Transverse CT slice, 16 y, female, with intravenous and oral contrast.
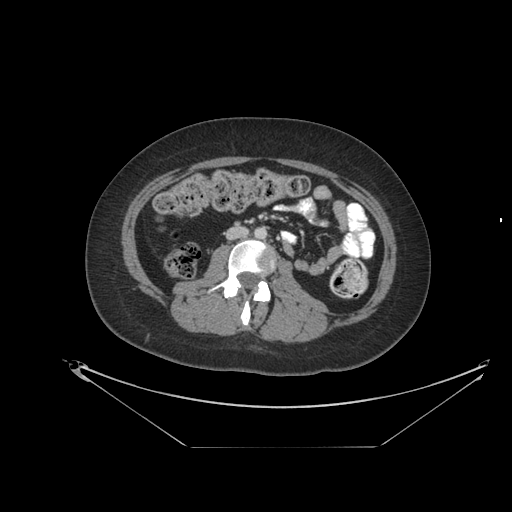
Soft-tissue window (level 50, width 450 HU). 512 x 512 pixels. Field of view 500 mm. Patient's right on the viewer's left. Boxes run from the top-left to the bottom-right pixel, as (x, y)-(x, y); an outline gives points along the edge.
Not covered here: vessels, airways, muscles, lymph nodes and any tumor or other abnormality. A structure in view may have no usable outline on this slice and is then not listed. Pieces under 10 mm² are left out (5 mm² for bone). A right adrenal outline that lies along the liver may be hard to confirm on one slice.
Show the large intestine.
Outline (260, 167) (283, 175) (306, 175) (310, 180) (309, 191) (296, 197) (285, 196) (264, 206) (259, 206) (254, 201) (239, 213) (231, 210) (217, 211) (208, 203) (192, 217) (167, 213) (161, 215) (161, 222) (156, 220) (159, 212) (152, 206) (153, 197) (188, 176) (200, 172) (208, 179) (217, 169) (254, 175); (158, 225)-(163, 231); outline (187, 241) (194, 242) (201, 248) (201, 255) (197, 262) (195, 274) (190, 279) (173, 277) (168, 274) (163, 268) (164, 258) (174, 244) (184, 243); (170, 230)-(179, 240); outline (346, 258) (355, 258) (360, 260) (368, 272) (367, 288) (361, 295) (355, 299) (339, 297) (329, 287) (329, 280) (336, 265) (341, 260).
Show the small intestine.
Outline (319, 185) (327, 186) (331, 192) (331, 198) (315, 199) (313, 201) (316, 208) (316, 216) (320, 220) (328, 220) (328, 226) (321, 227) (311, 224) (303, 215) (296, 211) (273, 209) (273, 206) (279, 203) (286, 205) (297, 204) (300, 199) (310, 196) (313, 193) (313, 189); outline (281, 230) (286, 230) (296, 237) (295, 244) (291, 246) (294, 252) (292, 257) (290, 257) (283, 248) (280, 235); outline (335, 200) (342, 200) (346, 205) (350, 202) (357, 202) (364, 208) (367, 225) (375, 234) (372, 255) (364, 258) (343, 253) (327, 265) (324, 271) (318, 275) (312, 275) (306, 270) (297, 269) (295, 267) (297, 260) (304, 260) (313, 265) (319, 258) (326, 257) (329, 248) (342, 242) (345, 233) (340, 229) (332, 208) (332, 203).
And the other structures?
Bones: outline (246, 240) (257, 240) (265, 246) (255, 259) (259, 270) (256, 272) (241, 271) (238, 273) (236, 277) (240, 283) (240, 286) (237, 289) (236, 294) (233, 296) (225, 297) (224, 287) (221, 284) (228, 278) (229, 275) (228, 261) (230, 258) (230, 254) (235, 246); outline (246, 302) (248, 303) (250, 314) (249, 320) (245, 325) (242, 322) (241, 314); outline (261, 281) (264, 281) (267, 284) (269, 290) (269, 299) (266, 301) (259, 301) (254, 299) (254, 295) (258, 290) (258, 284)
Skin surface: outline (238, 116) (295, 118) (341, 130) (373, 149) (393, 169) (411, 196) (429, 241) (429, 286) (413, 325) (376, 359) (344, 371) (323, 371) (295, 377) (199, 369) (168, 361) (127, 343) (99, 317) (88, 290) (85, 252) (90, 218) (105, 188) (130, 159) (159, 138) (197, 122)